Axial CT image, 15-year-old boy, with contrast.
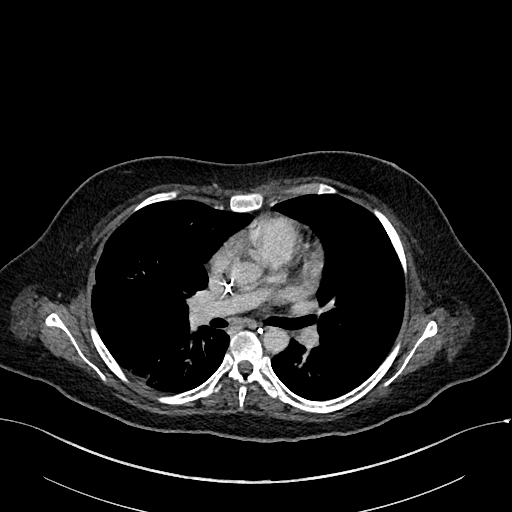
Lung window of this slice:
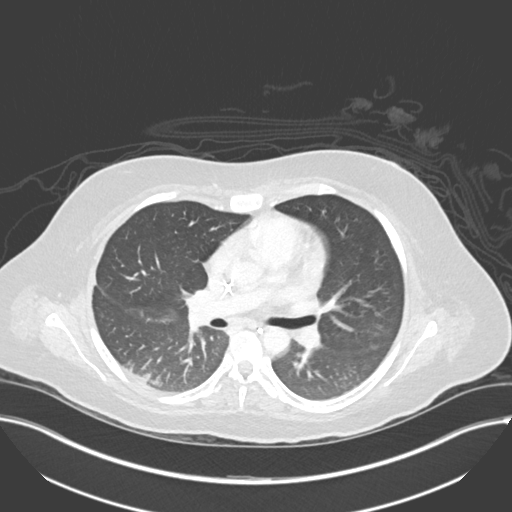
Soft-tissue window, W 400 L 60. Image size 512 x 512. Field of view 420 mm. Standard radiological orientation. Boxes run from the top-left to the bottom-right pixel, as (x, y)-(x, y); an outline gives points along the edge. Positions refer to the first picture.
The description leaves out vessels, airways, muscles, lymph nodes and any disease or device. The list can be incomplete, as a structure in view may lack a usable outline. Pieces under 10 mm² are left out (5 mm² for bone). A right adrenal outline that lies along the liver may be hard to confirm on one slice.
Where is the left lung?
Outline (306, 194) (336, 194) (370, 212) (383, 227) (403, 273) (403, 315) (389, 350) (368, 377) (348, 391) (328, 399) (308, 399) (295, 393) (272, 368) (272, 360) (284, 353) (292, 340) (305, 349) (301, 361) (293, 364) (301, 368) (312, 350) (320, 345) (318, 325) (312, 323) (287, 329) (267, 323) (272, 317) (299, 318) (312, 314) (319, 318) (337, 307) (335, 295) (323, 304) (316, 295) (326, 261) (321, 239) (306, 223) (275, 209) (281, 202).
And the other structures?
- Right lung: outline (178, 200) (193, 200) (214, 210) (248, 214) (250, 220) (225, 239) (203, 264) (207, 284) (193, 293) (181, 291) (187, 307) (190, 349) (194, 344) (192, 335) (200, 327) (208, 326) (215, 318) (226, 322) (224, 327) (216, 328) (229, 338) (221, 362) (198, 385) (184, 391) (164, 391) (148, 383) (148, 373) (134, 373) (130, 367) (121, 365) (110, 352) (94, 320) (92, 291) (96, 285) (96, 267) (114, 231) (145, 206) with a hole (188, 357) (192, 359) (190, 366) (184, 361)
- Heart: outline (263, 213) (291, 218) (310, 228) (319, 239) (323, 262) (315, 292) (317, 311) (294, 315) (287, 312) (289, 308) (286, 305) (273, 302) (226, 315) (215, 314) (208, 308) (204, 297) (209, 285) (206, 263) (228, 239)
- Spinal canal: (238, 360)-(252, 373)
- Esophagus: (248, 323)-(265, 338)
- Bones: outline (52, 313) (58, 316) (73, 338) (82, 355) (98, 369) (103, 375) (103, 379) (79, 354) (72, 340) (64, 330) (60, 327) (49, 326) (46, 324) (46, 318); outline (92, 330) (95, 331) (103, 345) (119, 367) (125, 379) (122, 379) (115, 374) (104, 361) (92, 339); outline (157, 194) (169, 194) (168, 199) (152, 201) (136, 209) (143, 201); outline (240, 332) (250, 332) (256, 337) (261, 347) (261, 357) (269, 359) (269, 364) (277, 378) (291, 392) (316, 402) (338, 398) (357, 388) (381, 366) (397, 346) (398, 349) (385, 373) (367, 392) (351, 403) (328, 412) (301, 409) (283, 401) (279, 395) (274, 397) (270, 395) (256, 379) (248, 381) (248, 376) (253, 371) (253, 364) (247, 359) (237, 363) (242, 381) (229, 375) (232, 369) (230, 367) (219, 377) (212, 391) (205, 396) (183, 403) (167, 403) (160, 400) (187, 392) (204, 383) (219, 368) (225, 356) (232, 355) (230, 350) (232, 338); (231, 194)-(261, 211); (239, 386)-(245, 405); (318, 185)-(333, 193); outline (376, 212) (383, 215) (395, 230) (403, 249) (405, 257) (405, 269) (388, 233) (382, 222) (376, 215); outline (431, 321) (435, 322) (437, 331) (432, 336) (423, 339) (415, 347) (413, 353) (402, 370) (389, 383) (385, 384) (399, 371) (405, 359) (423, 334) (426, 326)
- Skin surface: outline (320, 150) (343, 150) (386, 160) (408, 172) (429, 191) (461, 244) (497, 289) (510, 314) (510, 349) (492, 369) (474, 379) (452, 385) (410, 413) (365, 431) (303, 441) (265, 443) (207, 433) (158, 433) (133, 427) (71, 401) (42, 381) (0, 367) (0, 268) (42, 235) (68, 197) (85, 180) (116, 164) (150, 156) (180, 156) (213, 163) (245, 164)